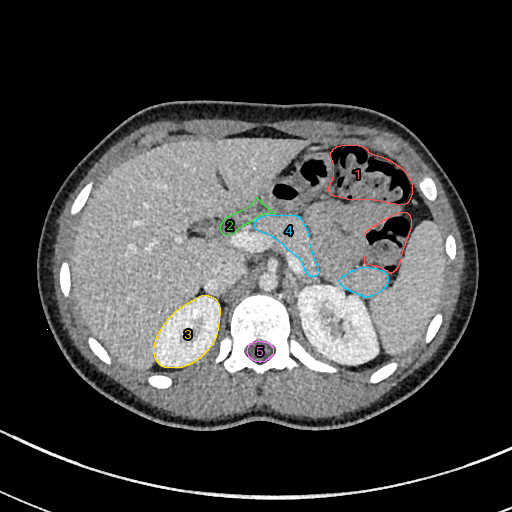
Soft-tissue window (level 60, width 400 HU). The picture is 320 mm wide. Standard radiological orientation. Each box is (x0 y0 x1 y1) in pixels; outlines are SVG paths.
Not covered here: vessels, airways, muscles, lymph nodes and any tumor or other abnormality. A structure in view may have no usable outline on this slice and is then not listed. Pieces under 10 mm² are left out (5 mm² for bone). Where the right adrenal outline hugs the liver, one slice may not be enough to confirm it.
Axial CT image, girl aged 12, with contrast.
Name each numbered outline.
1: large intestine
2: duodenum
3: right kidney
4: pancreas
5: spinal canal
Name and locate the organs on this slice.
Spinal canal: outline M256 341L267 342L273 347V354L265 361H255L250 358L246 352L248 345Z
Liver: outline M250 137L293 138L311 142L246 205L216 218L192 221L186 231L190 237L204 238L230 249L248 252L253 256L251 261L249 264L230 263L224 266L167 315L151 341L152 364L149 367L134 370L120 365L91 330L72 286V244L89 199L110 171L144 151L180 141Z
Spleen: outline M422 220L434 222L441 234L444 250L441 294L433 316L420 337L401 353L389 355L382 346L369 304L373 297L396 281L408 240Z
Stomach: outline M317 151L326 153L331 163L332 172L325 188L309 205L297 213L290 214L276 211L260 199V194L276 178L290 175L306 154Z
Pancreas: outline M265 215H296L300 217L309 236V243L319 271L317 275H308L298 257L270 235L254 228V222L256 219Z; outline M361 267L376 268L384 271L388 276V282L386 286L381 291L373 295L364 297L344 288L339 283V278L350 271Z
Duodenum: outline M256 197L275 213H265L259 215L252 221L240 227L234 233L227 235L223 234L220 230V224L222 221L231 214L248 207Z
Small intestine: outline M325 198L336 199L342 203L371 201L403 207L379 219L363 231L361 261L332 282L322 276L304 217L308 207Z
Large intestine: outline M340 145L363 146L370 153L386 158L401 167L412 183L409 201L405 204H395L373 199H347L331 195L328 191L333 176L330 152Z; outline M399 212H407L410 215L411 228L398 267L390 273L375 265L365 264L364 235L366 231L382 220Z
Right kidney: outline M201 295L215 298L220 307L218 330L213 343L200 358L188 365L182 367L161 366L153 353L158 332L177 309Z
Left kidney: outline M320 283L337 286L346 295H355L362 300L377 336L379 352L376 356L363 363L345 365L328 358L310 343L302 328L298 294L306 286Z
Bones: outline M64 263L68 265L70 274V287L67 295H65L62 291L59 279L60 270L62 264Z; outline M90 183L91 188L85 203L77 212L72 213L71 208L74 201L79 193Z; outline M90 338H93L104 349L110 359L109 363L103 361L93 352L88 342Z; outline M153 375L166 376L171 380V383L166 388L155 387L148 380Z; outline M257 295L269 296L285 308L290 328L286 339L288 345L294 340L314 359L336 370L322 372L310 369L291 352L288 355L296 365L290 369L287 366L281 369L273 367L257 372L246 366L231 372L224 366V362L232 354L231 349L217 362L222 340L227 338L233 342L230 330L234 310L247 297Z with a hole M257 337L268 341L276 348L274 355L261 365L254 363L244 353V348Z; outline M393 362L396 364V367L387 377L377 382H372L370 380L371 376L376 371L385 365Z; outline M425 178H430L435 186L436 195L435 198L432 200L429 199L420 188V183Z; (425 314 442 342); (445 236 456 259)
Skin surface: outline M179 100L355 105L396 120L425 146L452 183L469 216L479 270L475 302L463 334L443 364L415 392L378 415L335 429H297L267 421H252L224 429L199 431L163 425L133 413L103 395L73 368L54 338L38 290L37 254L46 214L70 173L116 127L145 108Z